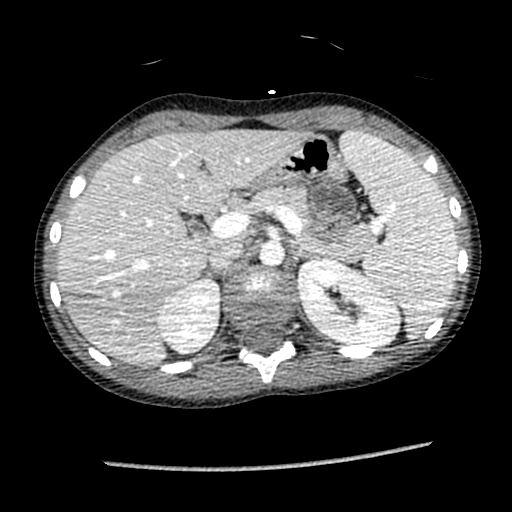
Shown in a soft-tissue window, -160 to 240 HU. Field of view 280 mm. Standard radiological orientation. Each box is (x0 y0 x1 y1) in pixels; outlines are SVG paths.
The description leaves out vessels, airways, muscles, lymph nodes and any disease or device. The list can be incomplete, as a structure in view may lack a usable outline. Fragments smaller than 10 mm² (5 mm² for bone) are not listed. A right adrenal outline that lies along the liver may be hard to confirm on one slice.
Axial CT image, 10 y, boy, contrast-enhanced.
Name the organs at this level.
Liver, right kidney, stomach, vertebral canal, pancreas, left kidney, small bowel and spleen.
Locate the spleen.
Outline M346 130L363 132L406 153L439 188L451 214L456 246L455 289L442 313L414 339L405 335L406 319L399 304L371 281L361 267L362 258L385 239L386 227L342 157L339 139Z; area 40.9 cm².
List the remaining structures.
Liver: outline M206 130H293L306 131L309 135L235 191L240 220L233 247L219 263L178 287L159 304L154 320L164 348V360L153 366L132 365L96 347L70 318L57 276L62 233L87 182L112 154L148 138Z; area 95.5 cm²
Right kidney: outline M203 278L213 280L219 289L217 327L211 338L200 349L193 353H180L173 349L161 335L157 321L158 314L170 296Z; area 10.6 cm²
Stomach: outline M315 134H323L334 145L349 175L346 182L324 181L314 186L278 185L262 189L249 197H243L240 194L241 189L247 183Z; area 10.0 cm²
Vertebral canal: (247 322 281 350)
Pancreas: outline M282 186L303 187L306 190L309 226L322 237H336L364 221L375 232L377 241L359 260L353 263L300 250L296 240L303 231V225L293 208L286 204H280L257 215L249 207L251 198L257 193Z; area 10.3 cm²
Left kidney: outline M310 258L335 260L356 269L396 305L399 329L390 342L378 348L355 347L330 339L313 326L302 307L297 285L298 270Z; area 19.9 cm²
Small bowel: (308 183 358 235); area 6.4 cm²
Bone: (49 222 61 243); (50 283 60 305); (70 176 84 197); (89 348 110 365); (162 361 191 373); outline M288 341L294 348V353L290 357L281 360L277 364L274 373L271 377V380L268 382H264L259 370L255 366L252 364H248L242 360L243 356L248 353L257 354L264 358H267L281 348Z; (340 346 372 358); (424 156 437 172); (424 319 442 338); (449 197 460 217); (457 250 467 272)
Body surface (skin): outline M305 92L345 94L387 110L430 141L461 180L477 218L481 263L469 311L454 337L427 362L369 385L311 395H274L209 409L147 405L115 395L92 382L53 342L42 319L34 287L36 232L59 180L113 123L154 98L191 93L253 99Z